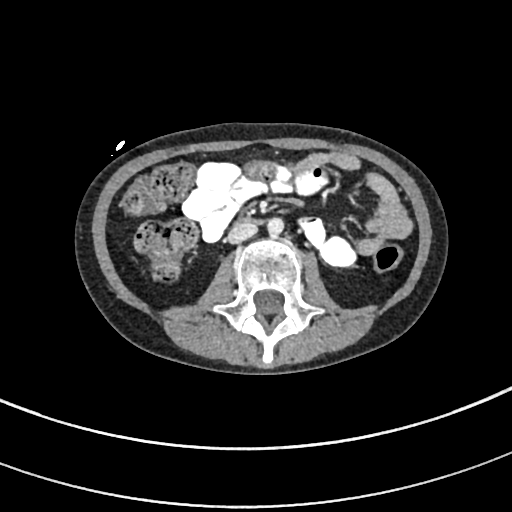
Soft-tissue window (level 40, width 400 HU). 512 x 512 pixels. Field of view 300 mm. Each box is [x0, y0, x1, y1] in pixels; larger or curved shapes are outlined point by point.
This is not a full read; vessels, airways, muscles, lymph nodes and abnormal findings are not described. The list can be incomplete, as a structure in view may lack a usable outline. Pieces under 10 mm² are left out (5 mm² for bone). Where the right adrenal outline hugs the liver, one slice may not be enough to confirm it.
Axial CT image, girl aged 10, with contrast.
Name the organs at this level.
Duodenum, small intestine and large intestine.
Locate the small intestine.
Outline 317,152 350,154 360,160 361,166 358,170 345,170 326,163 323,167 329,174 330,182 310,196 278,193 248,199 231,219 222,236 213,243 202,239 200,224 182,211 182,204 196,186 198,168 206,162 234,163 247,179 268,183 276,176 274,162 283,166; outline 369,171 381,174 394,186 400,202 411,218 412,229 403,239 388,238 371,255 359,254 352,265 346,267 329,265 306,238 303,230 296,224 296,220 306,216 319,217 323,220 328,238 340,236 353,247 359,239 375,236 376,233 366,228 366,221 376,209 380,198 365,185 366,172; 35.8 cm².
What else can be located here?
- Duodenum: [230, 217, 269, 228]
- Large intestine: outline 180,162 188,162 196,167 195,184 180,203 169,204 164,211 147,215 127,215 124,212 122,196 139,175 150,174 153,168 158,165; outline 180,217 191,220 197,226 198,238 195,245 181,257 179,277 173,283 166,284 152,278 151,260 148,255 136,252 133,238 137,228 146,220 154,219 167,223; [242, 159, 274, 182]; [373, 243, 403, 273]; 24.1 cm²
- Bones: outline 264,240 285,244 295,254 299,264 301,297 305,301 312,300 321,310 309,319 303,329 278,340 272,348 272,359 269,362 263,359 264,345 261,340 238,330 214,309 236,298 238,273 235,262 238,255 251,244 with a hole 265,288 276,289 285,298 286,318 270,335 264,332 253,317 253,295
- Skin surface: outline 226,122 297,122 346,130 392,148 427,177 437,193 447,223 447,258 431,300 404,333 386,345 325,367 278,375 242,375 193,367 145,351 123,337 106,320 82,280 74,250 76,217 88,187 125,150 173,132